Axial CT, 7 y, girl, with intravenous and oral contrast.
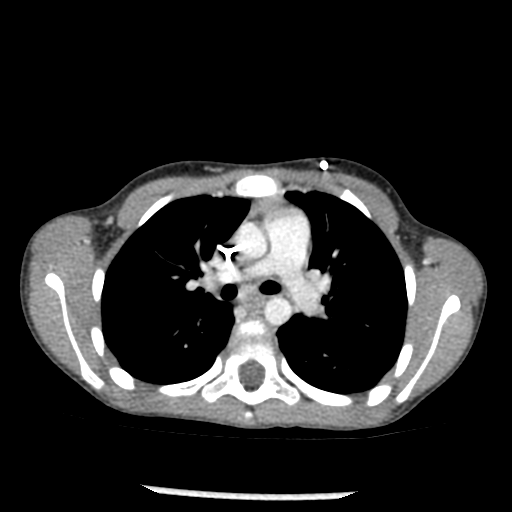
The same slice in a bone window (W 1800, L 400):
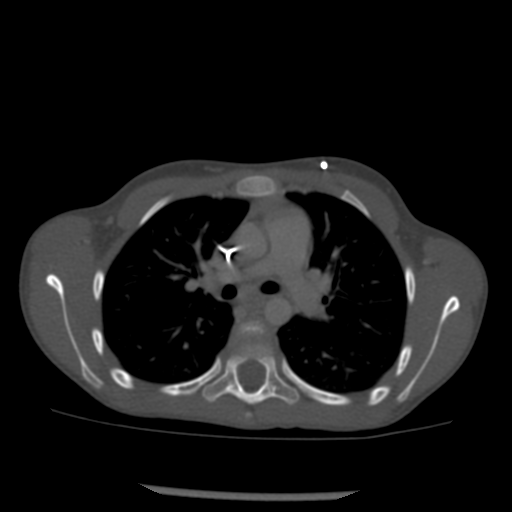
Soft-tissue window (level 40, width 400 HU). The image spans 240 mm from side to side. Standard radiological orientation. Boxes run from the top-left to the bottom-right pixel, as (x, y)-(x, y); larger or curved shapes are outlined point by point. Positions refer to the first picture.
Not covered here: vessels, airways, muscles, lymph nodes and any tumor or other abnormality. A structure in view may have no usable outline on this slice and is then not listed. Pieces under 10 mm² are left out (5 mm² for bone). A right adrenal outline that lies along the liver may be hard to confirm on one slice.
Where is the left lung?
Outline (313, 191) (350, 204) (370, 220) (389, 242) (403, 272) (407, 309) (399, 353) (376, 383) (362, 391) (338, 393) (312, 385) (291, 368) (278, 341) (278, 329) (294, 315) (308, 318) (325, 316) (322, 298) (331, 289) (332, 276) (328, 270) (310, 266) (312, 226) (304, 210) (288, 198) (291, 192) (305, 194).
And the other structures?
Spinal canal: (238, 360)-(265, 389)
Right lung: outline (202, 195) (240, 198) (249, 203) (247, 213) (231, 235) (215, 245) (208, 259) (199, 259) (197, 276) (190, 278) (184, 286) (188, 291) (202, 288) (220, 300) (222, 288) (227, 284) (233, 285) (236, 293) (229, 301) (233, 323) (225, 345) (201, 374) (175, 383) (145, 381) (120, 364) (104, 338) (102, 291) (106, 273) (126, 241) (159, 210) (176, 200)
Esophagus: (244, 291)-(262, 308)
Bones: outline (49, 273) (54, 273) (63, 284) (65, 307) (72, 335) (85, 362) (103, 383) (98, 388) (87, 381) (81, 373) (81, 367) (78, 356) (69, 338) (64, 323) (62, 304) (60, 298) (57, 292) (45, 282) (45, 277); (91, 327)-(103, 355); (92, 269)-(103, 300); (110, 367)-(133, 389); outline (167, 196) (171, 197) (169, 200) (156, 210) (143, 223) (139, 224) (142, 216) (147, 210) (158, 200); outline (257, 344) (270, 349) (275, 360) (277, 374) (297, 391) (299, 397) (294, 403) (289, 404) (277, 397) (269, 397) (263, 401) (249, 404) (230, 393) (224, 393) (210, 402) (202, 395) (203, 385) (189, 395) (170, 396) (160, 391) (163, 386) (188, 382) (201, 376) (213, 366) (218, 357) (221, 360) (221, 369) (204, 384) (210, 384) (224, 372) (226, 361) (231, 356) (239, 354) (246, 345) with a hole (249, 357) (256, 359) (265, 368) (264, 382) (253, 392) (244, 390) (237, 374) (237, 367); (236, 175)-(277, 196); (239, 321)-(264, 335); outline (282, 359) (285, 360) (288, 367) (294, 374) (310, 386) (325, 392) (345, 396) (350, 400) (350, 402) (346, 405) (332, 406) (320, 403) (310, 397) (284, 374) (281, 368); outline (345, 190) (348, 190) (365, 206) (369, 213) (369, 216) (366, 215) (355, 205) (341, 197); (368, 385)-(390, 405); (395, 344)-(412, 376); outline (451, 295) (457, 296) (460, 302) (460, 307) (457, 311) (450, 314) (442, 324) (435, 349) (431, 357) (415, 381) (407, 397) (402, 401) (398, 401) (396, 399) (397, 396) (416, 374) (426, 358) (438, 326) (443, 305); (405, 266)-(416, 304)
Skin surface: outline (316, 157) (350, 160) (378, 173) (419, 220) (463, 244) (483, 270) (485, 304) (469, 351) (456, 370) (404, 416) (382, 427) (344, 432) (238, 429) (194, 421) (141, 417) (123, 413) (96, 399) (41, 349) (22, 310) (20, 271) (30, 239) (49, 220) (98, 204) (144, 172) (173, 162) (206, 160) (256, 164)